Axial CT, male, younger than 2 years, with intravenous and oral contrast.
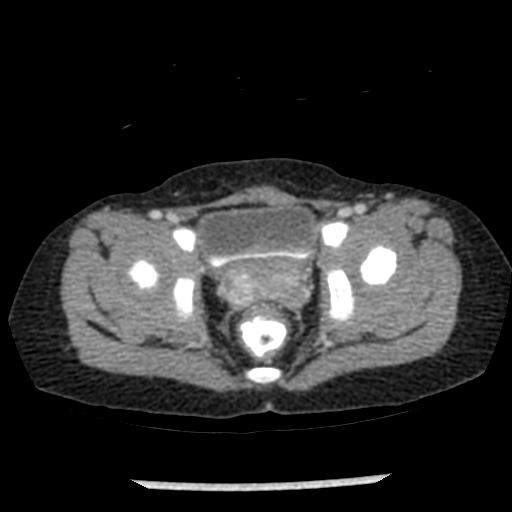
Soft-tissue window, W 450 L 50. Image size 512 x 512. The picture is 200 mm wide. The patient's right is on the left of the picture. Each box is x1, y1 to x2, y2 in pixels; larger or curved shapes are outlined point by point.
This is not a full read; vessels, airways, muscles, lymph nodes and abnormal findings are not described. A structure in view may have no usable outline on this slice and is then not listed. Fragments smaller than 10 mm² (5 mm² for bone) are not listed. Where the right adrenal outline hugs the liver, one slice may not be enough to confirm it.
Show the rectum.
At x1=237 y1=305 x2=291 y2=361; area 3.6 cm².
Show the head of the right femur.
At x1=126 y1=259 x2=161 y2=292; area 1.3 cm².
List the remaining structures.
Bladder: outline [287, 205, 306, 206, 315, 216, 317, 243, 310, 257, 243, 258, 218, 267, 210, 267, 204, 261, 198, 239, 198, 221, 204, 214, 216, 210]; area 9.2 cm²
Prostate gland: outline [259, 259, 283, 260, 302, 269, 309, 276, 313, 286, 313, 293, 305, 305, 297, 309, 271, 301, 258, 301, 243, 309, 235, 310, 217, 297, 216, 287, 231, 269, 243, 262]; area 5.9 cm²
Head of the left femur: x1=360 y1=243 x2=397 y2=284; area 1.7 cm²
Remaining bones: x1=173 y1=228 x2=195 y2=251; x1=173 y1=278 x2=194 y2=317; x1=248 y1=368 x2=279 y2=381; x1=322 y1=222 x2=347 y2=247; x1=327 y1=269 x2=353 y2=320
Body surface (skin): outline [260, 158, 314, 162, 349, 178, 410, 186, 447, 196, 469, 208, 488, 229, 510, 263, 503, 317, 483, 371, 450, 389, 398, 405, 298, 414, 267, 411, 226, 419, 115, 409, 41, 390, 22, 358, 9, 315, 22, 277, 46, 236, 62, 222, 106, 196, 145, 192, 179, 172, 203, 164]